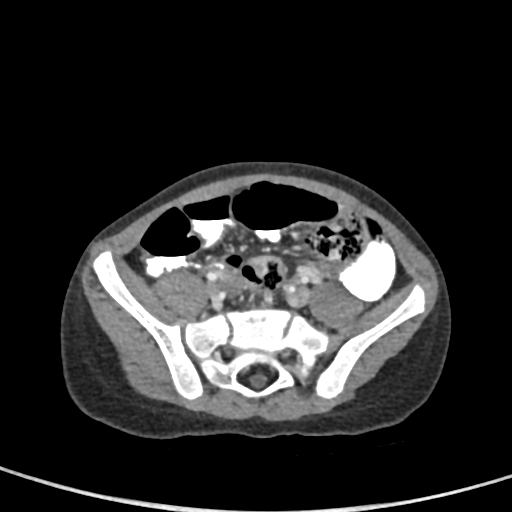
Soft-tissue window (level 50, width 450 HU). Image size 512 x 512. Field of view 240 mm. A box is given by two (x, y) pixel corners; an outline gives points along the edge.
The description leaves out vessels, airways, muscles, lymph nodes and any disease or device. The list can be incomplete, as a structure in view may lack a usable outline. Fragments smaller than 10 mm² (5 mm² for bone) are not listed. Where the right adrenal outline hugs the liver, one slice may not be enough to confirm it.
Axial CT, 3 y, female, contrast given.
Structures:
Large intestine: outline (256, 180) (313, 190) (375, 220) (382, 227) (395, 255) (395, 273) (385, 295) (377, 301) (365, 301) (311, 269) (308, 265) (309, 252) (297, 229) (283, 231) (277, 241) (268, 242) (247, 229) (234, 226) (218, 247) (202, 251) (189, 260) (193, 264) (208, 264) (232, 253) (246, 259) (266, 254) (277, 256) (285, 264) (286, 274) (274, 292) (263, 289) (256, 293) (245, 285) (242, 292) (230, 299) (229, 292) (218, 284) (220, 277) (210, 270) (199, 272) (184, 268) (156, 278) (147, 274) (139, 255) (138, 242) (157, 215) (173, 205) (229, 194). Bones: outline (106, 251) (110, 252) (120, 279) (135, 300) (158, 321) (169, 326) (179, 326) (184, 352) (193, 365) (201, 384) (202, 392) (197, 397) (189, 399) (177, 390) (155, 338) (102, 285) (93, 264) (95, 259); outline (219, 315) (225, 318) (229, 334) (225, 343) (215, 346) (207, 359) (228, 365) (244, 353) (264, 354) (275, 360) (288, 372) (293, 380) (292, 385) (280, 387) (264, 395) (247, 396) (237, 390) (221, 387) (211, 381) (202, 368) (203, 359) (189, 347) (185, 334) (188, 324) (200, 323) with a hole (256, 360) (269, 361) (279, 370) (279, 378) (259, 393) (244, 387) (235, 380) (236, 373) (242, 367); outline (252, 310) (288, 312) (290, 317) (283, 328) (283, 337) (287, 335) (294, 317) (301, 317) (311, 327) (327, 337) (325, 350) (314, 356) (313, 363) (304, 374) (302, 372) (304, 366) (302, 356) (293, 347) (286, 346) (269, 352) (259, 348) (244, 349) (233, 345) (230, 342) (233, 338) (233, 326) (227, 314); outline (416, 285) (424, 293) (423, 311) (395, 325) (370, 343) (355, 361) (340, 392) (330, 398) (319, 395) (316, 389) (318, 380) (332, 363) (342, 346) (352, 338) (371, 329) (394, 312). Skin surface: outline (232, 162) (295, 162) (344, 174) (385, 198) (427, 243) (447, 286) (451, 333) (437, 384) (427, 400) (409, 417) (396, 425) (359, 435) (245, 437) (233, 434) (149, 439) (119, 431) (89, 417) (72, 400) (60, 361) (60, 318) (68, 284) (86, 247) (117, 218) (171, 184) (200, 170).